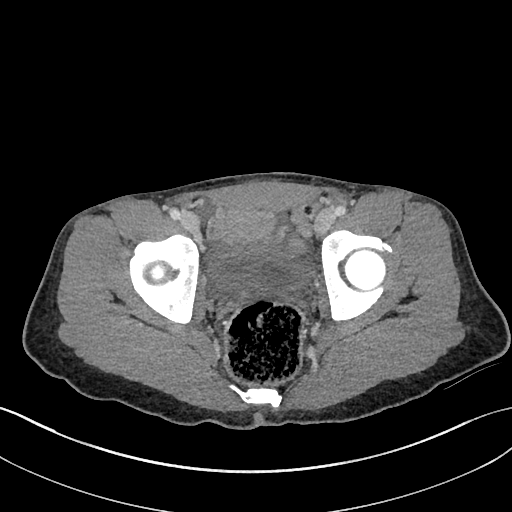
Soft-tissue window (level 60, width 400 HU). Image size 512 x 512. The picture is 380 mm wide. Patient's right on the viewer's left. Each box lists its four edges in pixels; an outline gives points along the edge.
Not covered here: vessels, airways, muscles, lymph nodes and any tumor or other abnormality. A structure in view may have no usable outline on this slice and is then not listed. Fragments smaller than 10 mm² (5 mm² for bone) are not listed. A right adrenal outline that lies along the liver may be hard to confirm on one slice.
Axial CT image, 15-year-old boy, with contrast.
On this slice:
Right femoral head: outline (156, 264) (163, 265) (166, 271) (160, 279) (153, 279) (148, 273) (149, 269). Small intestine: outline (217, 206) (237, 210) (275, 212) (275, 223) (277, 225) (289, 224) (306, 242) (309, 249) (308, 253) (301, 256) (297, 255) (278, 243) (243, 245) (222, 239) (207, 238) (205, 234) (206, 225) (212, 211). Urinary bladder at outline (241, 253) (268, 253) (289, 260) (301, 272) (303, 279) (301, 291) (292, 295) (256, 295) (219, 289) (212, 279) (213, 266) (225, 256). Rectum: outline (257, 299) (288, 301) (299, 306) (306, 315) (298, 373) (288, 381) (265, 387) (235, 382) (227, 374) (223, 361) (223, 332) (227, 319) (237, 308). Large intestine: outline (311, 202) (319, 202) (322, 204) (322, 207) (314, 218) (312, 234) (308, 237) (304, 237) (292, 222) (290, 215) (296, 207). The left femoral head is at outline (359, 250) (371, 250) (375, 252) (381, 257) (385, 266) (385, 274) (381, 281) (376, 286) (369, 289) (360, 289) (354, 286) (347, 278) (344, 270) (348, 258) (353, 253). Other bones: outline (176, 234) (188, 237) (198, 251) (198, 272) (192, 314) (186, 323) (172, 321) (149, 306) (134, 289) (129, 272) (129, 263) (138, 244) (143, 241) (161, 241) with a hole (155, 259) (163, 259) (178, 269) (180, 272) (177, 277) (162, 286) (148, 284) (141, 277) (141, 266); outline (232, 385) (242, 392) (246, 392) (252, 388) (273, 389) (281, 397) (281, 399) (276, 407) (274, 407) (269, 402) (249, 403) (243, 400) (241, 396) (230, 387); outline (339, 230) (347, 230) (356, 235) (377, 237) (387, 244) (391, 251) (368, 246) (356, 247) (337, 263) (340, 278) (355, 292) (366, 293) (378, 288) (381, 288) (382, 292) (375, 302) (360, 314) (348, 319) (335, 320) (331, 316) (321, 251) (324, 239). The skin surface is at outline (262, 172) (294, 172) (356, 184) (391, 186) (442, 204) (459, 225) (481, 284) (510, 325) (510, 349) (477, 371) (365, 419) (313, 425) (268, 424) (250, 429) (228, 429) (212, 423) (179, 425) (122, 403) (92, 399) (44, 371) (28, 355) (22, 339) (28, 310) (56, 239) (75, 215) (121, 196).